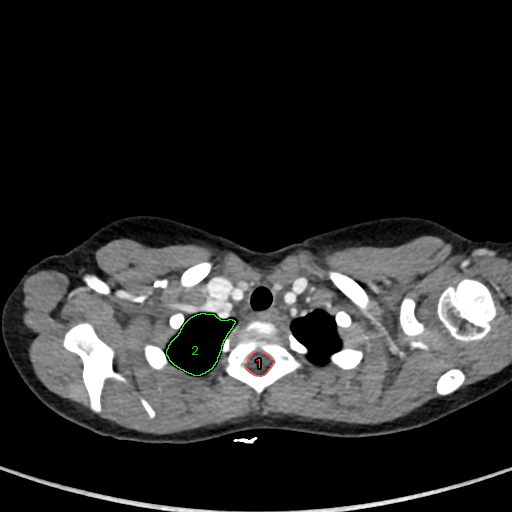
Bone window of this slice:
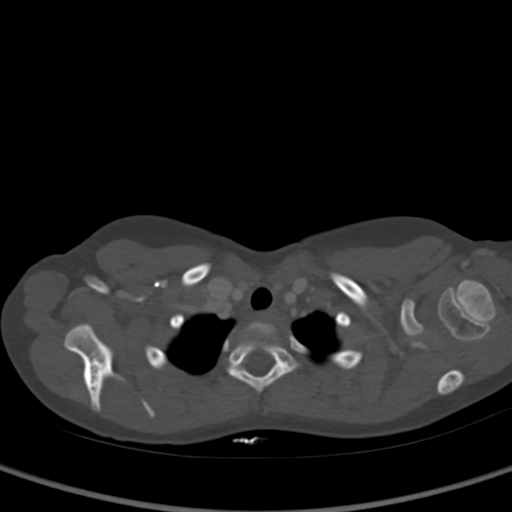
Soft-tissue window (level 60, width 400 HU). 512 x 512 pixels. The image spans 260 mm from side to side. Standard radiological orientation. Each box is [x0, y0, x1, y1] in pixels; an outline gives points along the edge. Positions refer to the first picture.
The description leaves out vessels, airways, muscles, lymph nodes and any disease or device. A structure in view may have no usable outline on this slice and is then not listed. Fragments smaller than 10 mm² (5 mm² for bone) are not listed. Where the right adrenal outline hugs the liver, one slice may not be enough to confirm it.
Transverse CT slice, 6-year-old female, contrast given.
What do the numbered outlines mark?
1: vertebral canal
2: right lung
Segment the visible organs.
Vertebral canal: [246, 350, 273, 376]
Right lung: outline 200,313 214,314 221,320 232,319 235,323 223,341 213,367 205,373 193,375 174,365 166,355 166,350 183,324 190,317; area 7.2 cm²
Left lung: [292, 311, 339, 363]; area 4.1 cm²
Esophagus: [256, 308, 279, 321]
Bone: outline 80,324 89,324 96,336 111,349 113,352 111,362 112,371 123,378 122,380 115,377 106,377 103,380 99,396 100,409 98,411 91,406 90,397 83,380 84,364 81,357 64,346 66,334; [145, 345, 166, 368]; [169, 314, 183, 328]; [181, 263, 210, 286]; outline 248,341 268,345 278,345 285,349 298,366 265,386 259,392 247,383 231,376 227,371 229,365 228,358 231,352 240,343 with a hole 257,345 260,345 275,360 271,369 263,376 254,376 240,365 244,358; [248, 322, 273, 333]; [289, 335, 305, 353]; outline 331,273 338,273 346,276 354,281 364,291 367,296 367,303 364,308 355,303 334,283 330,276; [332, 349, 362, 369]; [336, 311, 350, 327]; [400, 299, 423, 335]; [437, 369, 464, 394]; outline 466,279 476,281 487,289 495,309 495,315 487,323 489,330 480,338 467,340 455,337 438,314 438,304 442,294 449,287 455,291 458,285
Body surface (skin): outline 133,216 176,220 257,250 271,250 350,224 392,217 430,220 475,240 510,241 510,385 423,427 367,438 260,430 196,443 167,445 124,441 88,431 46,406 24,382 1,345 1,303 38,262 73,248 112,222